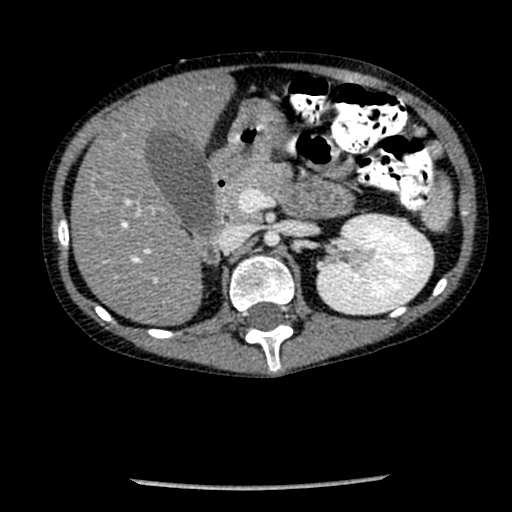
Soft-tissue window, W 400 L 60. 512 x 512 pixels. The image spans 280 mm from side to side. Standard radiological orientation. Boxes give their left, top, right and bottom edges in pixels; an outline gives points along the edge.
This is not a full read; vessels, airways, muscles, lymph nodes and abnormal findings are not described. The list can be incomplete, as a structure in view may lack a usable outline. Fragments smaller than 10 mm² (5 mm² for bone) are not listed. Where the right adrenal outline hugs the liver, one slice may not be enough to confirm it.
Pediatric CT, axial slice, 9 y, female.
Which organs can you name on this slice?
Spinal canal, liver, gallbladder, spleen, stomach, pancreas, duodenum, small intestine, large intestine and left kidney.
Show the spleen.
At left=421, top=172, right=452, bottom=231.
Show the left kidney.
Outline (367, 213) (397, 217) (421, 233) (433, 250) (433, 265) (420, 290) (399, 307) (374, 314) (350, 314) (334, 309) (322, 299) (316, 288) (316, 278) (323, 267) (333, 262) (341, 261) (354, 268) (373, 256) (372, 251) (348, 243) (341, 233) (348, 220).
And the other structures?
Spinal canal: left=247, top=303, right=282, bottom=331
Liver: outline (205, 74) (226, 74) (234, 81) (232, 93) (213, 125) (206, 145) (187, 126) (170, 118) (150, 122) (139, 139) (147, 177) (181, 230) (191, 238) (200, 259) (201, 300) (196, 311) (185, 321) (167, 325) (144, 323) (106, 304) (83, 277) (71, 234) (74, 186) (90, 144) (119, 109) (154, 88)
Gallbladder: outline (166, 121) (179, 124) (193, 134) (209, 165) (216, 187) (220, 221) (219, 234) (213, 239) (192, 233) (178, 220) (145, 167) (141, 150) (144, 132) (151, 124)
Stomach: outline (249, 98) (261, 99) (279, 108) (289, 126) (289, 135) (266, 162) (251, 165) (230, 179) (216, 177) (210, 165) (209, 156) (226, 143) (228, 132) (240, 105)
Pancreas: outline (282, 162) (287, 162) (292, 170) (291, 200) (287, 203) (279, 203) (260, 189) (244, 189) (237, 197) (238, 208) (244, 213) (260, 212) (263, 220) (235, 225) (224, 224) (221, 215) (224, 192) (228, 182) (254, 166); left=316, top=209, right=349, bottom=218
Duodenum: left=195, top=239, right=219, bottom=264; left=216, top=179, right=226, bottom=209
Small intestine: outline (304, 129) (323, 134) (353, 158) (354, 167) (341, 182) (355, 196) (352, 207) (325, 210) (311, 217) (293, 216) (282, 209) (292, 201) (296, 184) (316, 173) (296, 160) (286, 148) (288, 139)
Large intestine: outline (302, 74) (325, 77) (333, 87) (341, 82) (354, 82) (371, 90) (387, 91) (403, 102) (407, 120) (402, 130) (423, 141) (433, 165) (433, 190) (422, 207) (410, 210) (403, 205) (397, 193) (362, 185) (358, 181) (355, 172) (362, 156) (342, 148) (334, 139) (331, 124) (337, 113) (335, 109) (325, 111) (319, 125) (308, 125) (299, 119) (285, 89) (292, 77)
Bones: left=58, top=221, right=68, bottom=245; left=95, top=306, right=110, bottom=320; left=148, top=329, right=171, bottom=338; outline (261, 256) (272, 258) (287, 269) (293, 283) (293, 294) (286, 303) (280, 304) (274, 301) (261, 300) (240, 311) (234, 305) (230, 294) (233, 274) (244, 261); outline (279, 325) (289, 326) (292, 329) (292, 333) (280, 342) (278, 347) (279, 367) (273, 370) (270, 369) (263, 346) (259, 342) (250, 343) (246, 340) (245, 337) (252, 329) (267, 332) (275, 329); left=391, top=307, right=405, bottom=316; left=434, top=279, right=446, bottom=295
Skin surface: outline (262, 50) (333, 54) (380, 66) (426, 92) (457, 119) (477, 154) (487, 194) (487, 247) (474, 284) (443, 322) (418, 337) (367, 355) (280, 377) (234, 377) (179, 369) (129, 357) (100, 345) (64, 310) (46, 270) (42, 250) (41, 201) (46, 171) (56, 148) (90, 107) (144, 72) (187, 58)